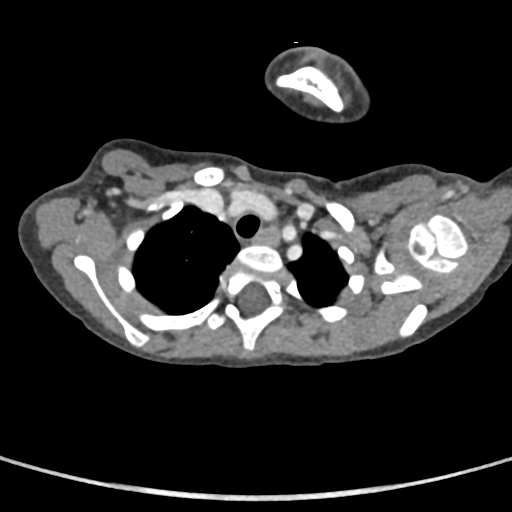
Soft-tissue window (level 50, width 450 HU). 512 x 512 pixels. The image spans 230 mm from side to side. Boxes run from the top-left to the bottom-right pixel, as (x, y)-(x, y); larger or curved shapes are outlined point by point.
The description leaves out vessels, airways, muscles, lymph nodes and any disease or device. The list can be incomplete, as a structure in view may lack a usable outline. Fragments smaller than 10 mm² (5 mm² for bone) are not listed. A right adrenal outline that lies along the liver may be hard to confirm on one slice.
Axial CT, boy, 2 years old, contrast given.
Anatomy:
Vertebral canal: outline (253, 282) (259, 283) (263, 286) (267, 293) (268, 301) (261, 311) (257, 314) (253, 316) (247, 316) (243, 314) (239, 309) (237, 304) (237, 298) (242, 290) (248, 284). Right lung: outline (189, 206) (227, 225) (239, 249) (218, 275) (211, 298) (193, 311) (174, 314) (140, 292) (133, 265) (136, 252) (148, 232). Left lung at outline (307, 234) (319, 238) (328, 245) (336, 255) (347, 276) (346, 283) (335, 294) (328, 305) (317, 306) (309, 303) (302, 296) (298, 288) (298, 281) (289, 267) (291, 263) (302, 257) (304, 253) (303, 239). Esophagus at (255, 225)-(280, 247). The bone is at outline (78, 256) (86, 256) (92, 260) (95, 269) (95, 277) (105, 299) (122, 319) (146, 337) (146, 340) (142, 344) (137, 345) (130, 341) (126, 336) (123, 326) (118, 321) (116, 321) (115, 318) (111, 318) (109, 316) (111, 313) (110, 308) (96, 289) (92, 280) (85, 272) (76, 266) (74, 261); (118, 268)-(133, 290); (127, 231)-(142, 249); outline (212, 302) (215, 302) (215, 306) (212, 312) (222, 319) (221, 324) (215, 328) (211, 327) (204, 320) (200, 323) (183, 329) (153, 329) (146, 325) (141, 318) (145, 314) (153, 316) (183, 316) (195, 312); (164, 201)-(183, 217); (195, 168)-(222, 186); outline (269, 281) (275, 282) (279, 287) (281, 297) (279, 306) (281, 311) (276, 317) (268, 322) (261, 329) (254, 341) (253, 346) (251, 348) (248, 348) (244, 344) (242, 332) (234, 320) (228, 315) (226, 309) (229, 305) (233, 306) (237, 310) (240, 317) (245, 320) (263, 313) (273, 304) (273, 301) (265, 285) (265, 283); (228, 272)-(251, 293); outline (251, 246) (264, 246) (275, 251) (281, 262) (280, 267) (274, 271) (262, 271) (243, 263) (239, 259) (239, 254) (244, 249); outline (305, 67) (311, 67) (318, 70) (332, 83) (342, 103) (340, 109) (335, 110) (331, 108) (311, 93) (293, 87) (285, 87) (278, 83) (278, 79) (280, 77) (291, 74); (288, 283)-(297, 295); (321, 306)-(345, 321); (328, 204)-(353, 230); (338, 247)-(353, 262); (349, 276)-(363, 292); (376, 254)-(393, 273); (382, 276)-(419, 293); (400, 305)-(426, 335); outline (435, 216) (442, 216) (453, 222) (466, 243) (464, 253) (454, 260) (455, 266) (449, 271) (436, 271) (424, 266) (416, 259) (409, 247) (410, 234) (413, 228) (417, 225) (426, 225). Body surface (skin): outline (125, 139) (177, 150) (217, 152) (265, 168) (331, 178) (354, 176) (399, 164) (420, 164) (478, 178) (510, 168) (510, 272) (455, 322) (428, 339) (385, 357) (309, 366) (222, 367) (163, 363) (133, 355) (97, 336) (49, 293) (29, 263) (19, 237) (22, 216) (35, 199) (78, 174) (102, 147); outline (298, 47) (329, 51) (354, 69) (367, 93) (367, 104) (360, 116) (342, 123) (315, 121) (295, 113) (274, 96) (266, 80) (268, 68) (278, 55).